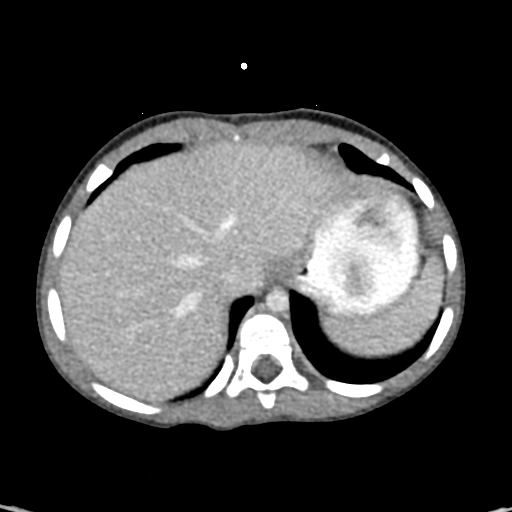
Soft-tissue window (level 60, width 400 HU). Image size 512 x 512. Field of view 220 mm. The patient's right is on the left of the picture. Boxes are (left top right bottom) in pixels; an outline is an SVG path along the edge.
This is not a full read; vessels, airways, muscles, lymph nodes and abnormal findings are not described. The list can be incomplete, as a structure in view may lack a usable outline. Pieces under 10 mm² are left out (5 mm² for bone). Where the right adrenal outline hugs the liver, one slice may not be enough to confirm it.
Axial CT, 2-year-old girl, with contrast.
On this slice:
[{"structure": "liver", "location": ["outline M232 141L294 143L325 156L365 187L334 200L317 216L300 253L291 261L279 260L266 268V288L262 292L241 295L230 303L225 350L205 381L181 395L162 401L130 397L90 372L70 346L58 282L68 238L86 209L131 167L198 144Z"]},
{"structure": "right lung", "location": ["outline M156 144L173 146V149L146 159L132 161L117 172L118 167L132 155L149 146H153Z", "(231 302 249 332)"]},
{"structure": "spinal canal", "location": ["(254 357 281 381)"]},
{"structure": "esophagus", "location": ["(267 262 291 284)"]},
{"structure": "left lung", "location": ["outline M294 300L303 304L309 311L315 339L346 371L349 365L372 369L378 367L387 368L400 363L404 358L415 352L418 351V354L398 371L374 381L352 382L332 377L321 371L308 357L294 332L292 321V302Z", "outline M342 145L350 146L360 152L372 162L388 168L394 172L398 178L396 180L384 175H380L378 173L354 170L348 164L341 153Z"]},
{"structure": "stomach", "location": ["outline M381 187L403 192L417 207L422 234V262L418 277L401 300L374 316L358 320L332 317L311 295L294 284V268L306 248L312 227L329 207L342 199Z"]},
{"structure": "spleen", "location": ["outline M435 249L442 267L439 306L428 328L412 346L392 354L367 356L348 351L330 338L323 326L326 320L366 321L389 311L403 301L417 285L427 260Z"]},
{"structure": "skeleton", "location": ["(47 289 64 340)", "(53 216 70 256)", "(87 164 111 191)", "outline M93 384H98L106 387L129 398L134 399L138 402L157 408L159 410L147 414L122 408L101 396L95 390Z", "(205 355 233 396)", "outline M258 314L270 315L283 325L289 338L292 365L307 382L303 390L293 386L278 388L273 405L269 408L262 404L257 392L251 387H246L233 396L226 391L238 368L242 349L240 344L242 326L248 319Z with a hole M261 353H270L283 367L281 373L268 384H263L250 373L252 362Z", "(327 381 381 397)", "(412 178 433 207)", "(426 308 452 357)", "(443 235 456 271)"]},
{"structure": "outer skin contour", "location": ["outline M289 109L331 112L370 128L398 148L440 194L455 224L465 268L463 314L446 354L424 378L391 401L363 414L334 421L273 422L232 429L191 425L158 427L121 417L88 400L61 376L51 362L42 343L36 316L40 253L51 220L75 178L107 142L151 116L173 111L243 113Z"]}]